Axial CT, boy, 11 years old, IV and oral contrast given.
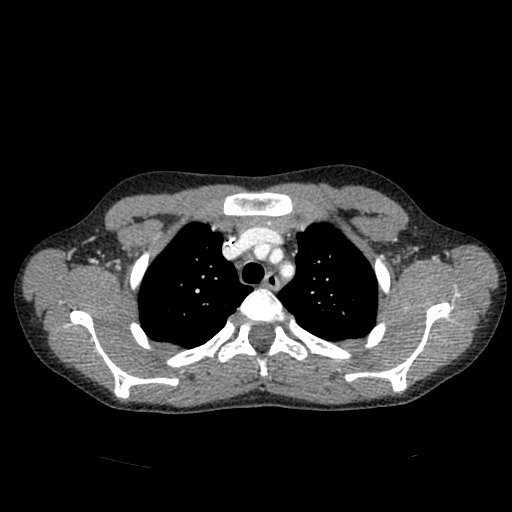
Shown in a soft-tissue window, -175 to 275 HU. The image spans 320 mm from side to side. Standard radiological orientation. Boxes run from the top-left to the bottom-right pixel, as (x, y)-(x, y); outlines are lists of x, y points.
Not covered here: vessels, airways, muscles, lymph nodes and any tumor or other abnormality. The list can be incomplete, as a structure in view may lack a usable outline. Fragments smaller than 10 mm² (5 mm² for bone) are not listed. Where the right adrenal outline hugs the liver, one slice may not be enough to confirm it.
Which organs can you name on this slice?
Spinal canal, right lung, left lung, thymus and esophagus.
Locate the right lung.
Outline (191, 224) (202, 224) (212, 234) (221, 237) (221, 255) (233, 266) (237, 281) (251, 289) (225, 318) (222, 327) (204, 341) (189, 346) (152, 338) (142, 326) (139, 299) (149, 268).
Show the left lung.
Outline (314, 224) (326, 225) (338, 232) (364, 258) (373, 273) (375, 314) (371, 328) (363, 335) (337, 338) (317, 335) (304, 328) (278, 296) (296, 275) (298, 236).
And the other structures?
Spinal canal: outline (256, 327) (270, 327) (273, 332) (273, 341) (271, 345) (265, 350) (260, 350) (256, 348) (252, 343) (251, 334) (254, 328)
Thymus: outline (258, 216) (284, 218) (289, 223) (288, 229) (286, 231) (280, 232) (272, 227) (265, 225) (251, 225) (243, 228) (239, 232) (237, 231) (236, 222) (239, 219)
Esophagus: (264, 271)-(279, 291)
Skeleton: outline (74, 310) (83, 311) (90, 316) (92, 319) (95, 336) (100, 347) (108, 358) (122, 371) (128, 375) (143, 379) (158, 377) (176, 378) (178, 380) (177, 384) (171, 385) (158, 382) (134, 384) (128, 388) (129, 394) (127, 397) (124, 398) (116, 395) (114, 391) (114, 375) (104, 361) (101, 354) (96, 349) (95, 342) (89, 330) (81, 324) (74, 324) (70, 319) (70, 314); outline (146, 253) (148, 254) (147, 265) (140, 280) (133, 288) (130, 283) (132, 269) (135, 263); outline (133, 323) (137, 324) (144, 333) (149, 346) (148, 348) (143, 347) (136, 341) (130, 329) (130, 326); outline (228, 322) (230, 322) (233, 325) (233, 331) (231, 335) (219, 345) (212, 356) (205, 355) (194, 362) (181, 365) (178, 367) (168, 364) (167, 361) (180, 352) (190, 350) (205, 344) (215, 336); outline (244, 324) (249, 325) (247, 337) (248, 342) (255, 352) (254, 355) (249, 355) (246, 353) (237, 353) (225, 361) (220, 361) (218, 358) (219, 352) (224, 346) (233, 342) (237, 338) (240, 328); outline (240, 193) (283, 194) (291, 200) (292, 209) (286, 214) (276, 216) (232, 215) (224, 213) (223, 207) (226, 198) (228, 196); outline (262, 289) (270, 292) (279, 302) (283, 315) (282, 319) (276, 318) (267, 321) (253, 320) (242, 312) (240, 307) (246, 298) (253, 292); (258, 360)-(267, 375); outline (278, 326) (291, 340) (298, 343) (305, 349) (307, 354) (304, 358) (300, 360) (284, 351) (278, 351) (273, 354) (269, 353) (276, 336) (275, 329); outline (291, 320) (293, 320) (301, 329) (321, 340) (333, 344) (346, 351) (349, 354) (349, 356) (347, 358) (340, 359) (312, 352) (307, 345) (291, 330) (289, 325); outline (443, 302) (447, 302) (451, 309) (446, 317) (440, 317) (431, 324) (426, 342) (422, 350) (412, 361) (406, 372) (406, 386) (402, 390) (395, 391) (392, 387) (392, 383) (387, 378) (376, 376) (361, 376) (350, 381) (345, 378) (347, 374) (351, 373) (378, 373) (386, 371) (403, 363) (414, 352) (422, 340) (426, 328) (425, 322) (427, 310) (433, 305); outline (381, 323) (385, 327) (381, 339) (375, 345) (367, 347) (366, 344) (368, 342) (368, 337) (370, 333) (377, 325); outline (377, 259) (379, 259) (384, 265) (389, 274) (389, 288) (386, 292) (380, 285) (376, 275) (375, 263)
Outer skin contour: outline (333, 164) (358, 166) (387, 178) (429, 217) (480, 241) (503, 269) (508, 286) (507, 297) (488, 343) (463, 370) (429, 392) (399, 405) (344, 411) (284, 407) (241, 407) (180, 414) (128, 411) (110, 407) (90, 396) (49, 368) (30, 346) (14, 303) (14, 286) (22, 263) (40, 242) (81, 220) (121, 181) (155, 170) (263, 176)